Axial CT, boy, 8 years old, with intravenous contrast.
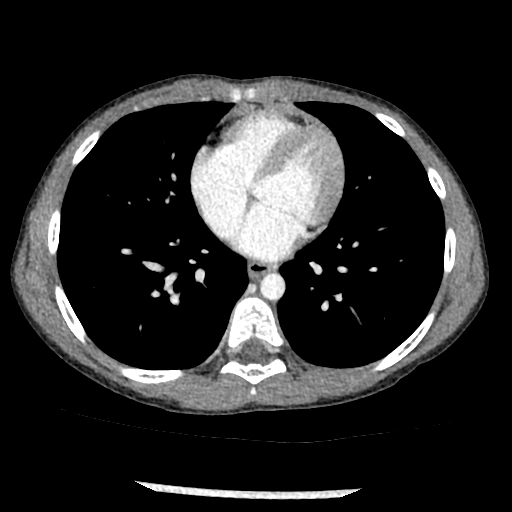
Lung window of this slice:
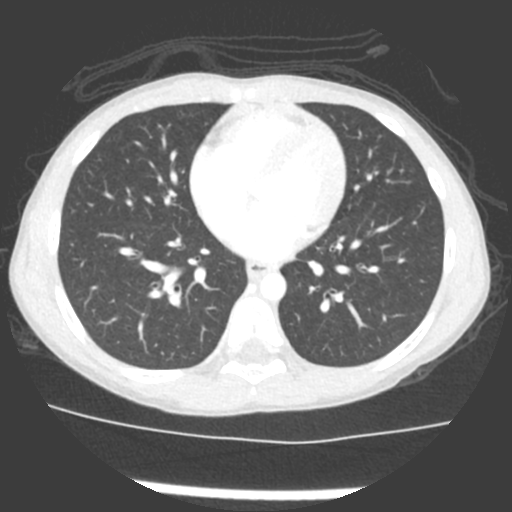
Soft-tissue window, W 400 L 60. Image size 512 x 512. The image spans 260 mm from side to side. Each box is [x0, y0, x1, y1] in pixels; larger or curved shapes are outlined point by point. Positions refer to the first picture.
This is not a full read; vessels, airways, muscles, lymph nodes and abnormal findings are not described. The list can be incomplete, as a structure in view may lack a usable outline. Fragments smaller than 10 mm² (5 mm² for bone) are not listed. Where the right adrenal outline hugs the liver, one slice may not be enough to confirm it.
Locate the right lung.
Outline 191,102 220,102 230,106 193,156 189,191 197,214 208,230 245,261 247,284 233,304 215,348 202,361 190,367 147,369 108,354 95,343 76,314 58,269 62,205 76,167 113,124 135,112 with a hole 169,189 176,194 165,204 163,199 with a hole 121,247 130,247 134,254 121,254 with a hole 191,257 206,270 206,288 198,282 192,283 195,268 187,263 with a hole 142,259 158,261 170,269 180,270 174,283 175,290 182,292 178,306 173,306 165,296 149,296 151,290 161,287 162,275 145,268 139,262.
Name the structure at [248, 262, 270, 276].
Esophagus.
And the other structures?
Heart: outline 259,111 278,112 322,126 335,139 343,164 341,193 325,226 295,253 278,260 247,256 221,240 203,219 190,184 194,159 202,144 230,120
Thymus: [225, 104, 259, 119]; outline 272,102 282,103 296,108 318,121 312,121 301,115 291,112 279,111 265,105 267,103
Spinal canal: outline 250,337 260,338 266,343 268,352 266,357 262,361 256,363 248,362 241,357 240,347 242,343
Left lung: outline 306,102 354,106 368,112 398,136 423,167 443,213 443,267 425,316 388,353 350,367 319,365 301,357 284,334 278,316 278,303 286,292 286,280 280,269 324,232 338,209 346,185 346,162 340,142 317,115 301,107 with a hole 311,259 323,267 320,276 308,266 with a hole 337,265 345,265 350,271 341,274 335,270 with a hole 336,291 344,293 341,302 331,297 with a hole 325,297 330,300 330,307 323,312 319,305 with a hole 349,303 358,313 362,326 357,324 349,310
Bones: outline 56,211 59,215 59,232 56,249 53,253 51,253 47,245 47,231 52,214; outline 56,287 58,287 63,292 79,321 84,333 83,341 80,340 73,333 66,323 57,303 55,295; [72, 132, 98, 163]; outline 128,368 141,370 178,370 181,374 175,379 168,380 165,382 144,383 133,380 124,375 122,369; outline 276,359 283,363 285,366 285,371 265,377 257,383 251,383 234,373 223,373 221,371 221,369 231,361 234,361 244,366 248,364 259,364 264,366; outline 254,297 263,301 270,309 277,333 282,342 275,346 261,338 250,336 233,348 228,344 228,340 235,309 242,300; outline 432,313 433,318 427,331 409,352 395,363 383,369 375,368 390,353 404,342; [376, 113, 404, 135]; [428, 168, 445, 198]; outline 450,228 455,235 456,249 454,264 449,271 446,271 444,268 444,250 446,234
Skin surface: outline 186,74 231,78 295,76 319,80 375,96 410,117 435,143 459,176 475,208 483,235 488,265 487,291 479,311 456,340 394,384 359,399 315,408 229,415 177,413 140,403 100,385 59,357 29,324 12,288 11,262 28,202 59,147 87,117 136,88